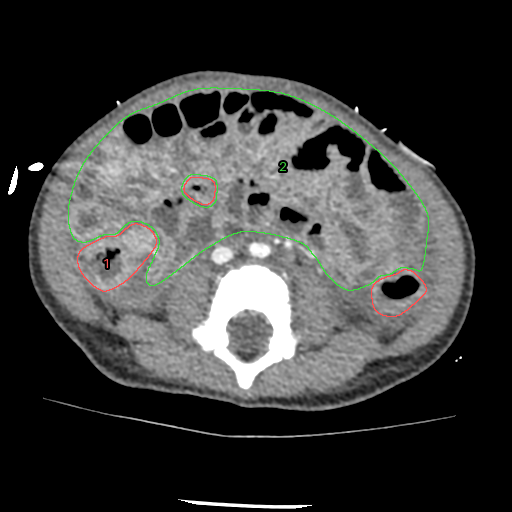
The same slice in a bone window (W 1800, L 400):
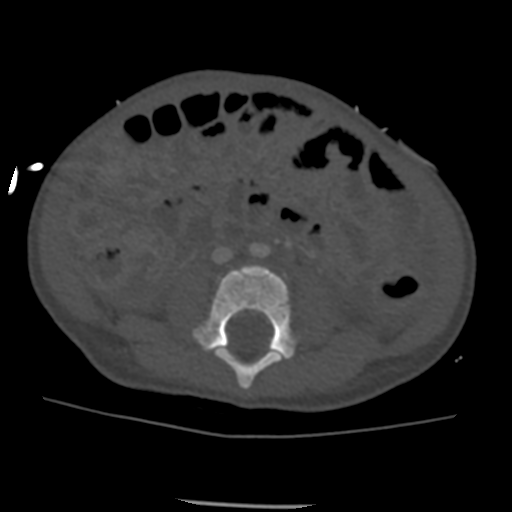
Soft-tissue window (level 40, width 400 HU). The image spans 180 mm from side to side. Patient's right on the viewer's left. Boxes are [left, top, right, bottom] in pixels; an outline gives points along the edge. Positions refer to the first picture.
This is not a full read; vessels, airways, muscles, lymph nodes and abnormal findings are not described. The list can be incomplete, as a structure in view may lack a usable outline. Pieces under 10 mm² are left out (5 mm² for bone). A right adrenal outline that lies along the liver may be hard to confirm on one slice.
Pediatric CT, axial slice, female under 2 years old, with intravenous contrast.
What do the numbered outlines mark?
1: large intestine
2: small intestine
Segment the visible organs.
Small intestine: outline 210,87 269,90 294,96 334,116 377,149 411,186 427,212 428,232 421,270 401,267 379,276 368,285 347,290 325,273 302,243 269,233 241,231 206,248 161,282 149,285 146,272 159,240 147,224 131,221 115,234 104,234 86,242 74,239 68,224 72,187 83,162 99,141 119,121 137,110 188,90 with a hole 191,174 206,175 216,181 216,199 210,206 200,206 182,193 182,184
Large intestine: outline 134,223 146,226 153,232 156,238 155,247 137,270 123,283 106,291 96,288 83,276 78,267 79,251 100,238 119,234; [183, 177, 215, 204]; [371, 269, 426, 316]
Bones: outline 246,266 265,268 285,284 289,325 295,344 291,356 267,366 256,374 249,386 242,387 232,368 212,351 205,349 193,332 210,315 222,279 228,273 with a hole 244,309 263,313 273,328 267,351 251,363 239,361 227,349 227,322
Skin surface: outline 200,72 279,79 325,92 416,152 437,172 458,203 469,227 475,269 471,300 460,330 448,349 428,368 373,397 336,409 299,412 245,407 189,395 148,391 117,382 99,370 53,319 36,292 28,262 30,219 46,175 66,148 100,118 153,86